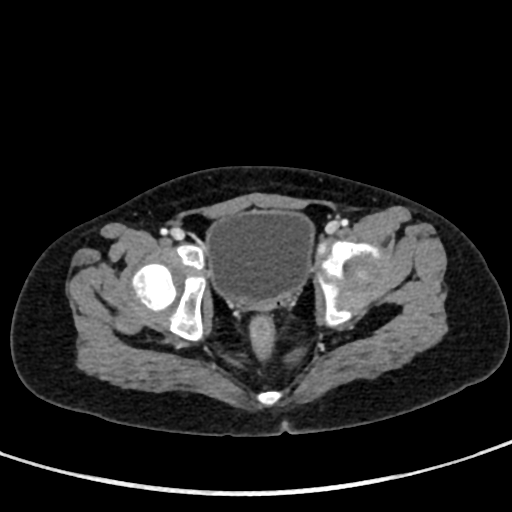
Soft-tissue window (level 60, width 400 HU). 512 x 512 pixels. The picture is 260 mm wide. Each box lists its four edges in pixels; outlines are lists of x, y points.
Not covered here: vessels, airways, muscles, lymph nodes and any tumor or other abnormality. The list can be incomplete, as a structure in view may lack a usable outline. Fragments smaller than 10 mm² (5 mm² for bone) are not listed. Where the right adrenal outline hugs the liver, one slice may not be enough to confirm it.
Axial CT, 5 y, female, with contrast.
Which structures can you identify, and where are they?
- Right femoral head: left=133, top=265, right=175, bottom=310; 3.7 cm²
- Urinary bladder: outline (256, 210) (303, 214) (312, 223) (314, 236) (307, 275) (298, 289) (273, 301) (245, 304) (225, 297) (213, 284) (206, 234) (210, 225) (219, 218); 22.1 cm²
- Rectum: left=250, top=314, right=275, bottom=361; 2.6 cm²
- Left femoral head: left=357, top=269, right=368, bottom=279
- Other bones: left=170, top=277, right=204, bottom=340; left=177, top=246, right=203, bottom=269; left=258, top=392, right=279, bottom=403; outline (320, 280) (325, 284) (332, 285) (336, 289) (336, 294) (334, 297) (334, 307) (338, 312) (349, 312) (350, 315) (347, 319) (336, 324) (330, 324) (328, 322) (326, 319) (326, 296); outline (337, 242) (366, 244) (374, 248) (377, 254) (374, 255) (371, 251) (360, 251) (358, 253) (355, 253) (343, 261) (341, 265) (340, 277) (331, 275) (328, 273) (323, 264) (332, 255) (332, 247)
- Skin surface: outline (246, 165) (289, 166) (334, 174) (394, 192) (448, 219) (480, 251) (510, 305) (510, 353) (490, 376) (436, 403) (378, 423) (311, 435) (248, 438) (163, 433) (61, 409) (33, 394) (14, 367) (10, 328) (24, 281) (49, 245) (83, 222) (170, 179) (207, 168)